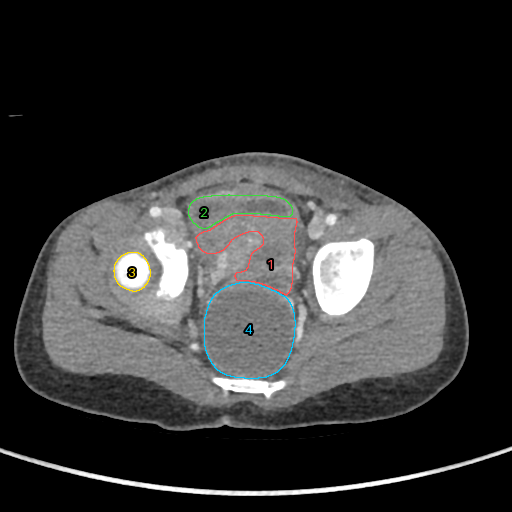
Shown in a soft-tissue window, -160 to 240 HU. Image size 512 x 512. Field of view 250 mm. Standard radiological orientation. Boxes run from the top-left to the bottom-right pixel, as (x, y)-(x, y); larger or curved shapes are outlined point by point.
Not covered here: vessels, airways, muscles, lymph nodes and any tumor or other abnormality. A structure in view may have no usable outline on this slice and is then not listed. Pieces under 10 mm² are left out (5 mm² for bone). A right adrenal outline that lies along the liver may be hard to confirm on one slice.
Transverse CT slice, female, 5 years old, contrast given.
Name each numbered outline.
1: large intestine
2: urinary bladder
3: right femoral head
4: rectum
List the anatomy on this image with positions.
- Right femoral head: (113, 252)-(150, 291)
- Urinary bladder: (188, 194)-(292, 228)
- Large intestine: outline (234, 215) (296, 218) (292, 283) (286, 295) (258, 282) (236, 280) (234, 276) (236, 272) (246, 269) (251, 253) (263, 243) (263, 238) (257, 231) (249, 231) (235, 237) (223, 250) (216, 253) (206, 253) (198, 247) (195, 237) (199, 233)
- Rectum: outline (239, 282) (259, 284) (278, 292) (288, 299) (294, 312) (294, 337) (289, 356) (277, 372) (266, 377) (226, 375) (214, 367) (205, 350) (204, 317) (208, 304) (220, 289)
- Uterus and cervix: (226, 233)-(261, 270)
- Other bones: outline (157, 231) (160, 231) (163, 234) (163, 238) (167, 243) (172, 244) (176, 248) (182, 250) (187, 259) (187, 276) (184, 285) (181, 291) (173, 297) (158, 294) (164, 269) (161, 261) (146, 238) (148, 234); outline (217, 378) (225, 378) (231, 380) (258, 380) (265, 382) (269, 385) (281, 382) (283, 385) (269, 395) (266, 395) (261, 392) (235, 391) (231, 389) (225, 389) (216, 382); outline (361, 239) (368, 240) (373, 246) (373, 264) (367, 288) (359, 301) (348, 311) (337, 315) (329, 314) (322, 309) (316, 296) (313, 277) (314, 259) (319, 250) (327, 244) (354, 242)
- Outer skin contour: outline (244, 152) (286, 154) (344, 174) (400, 203) (433, 232) (453, 264) (467, 312) (467, 351) (454, 378) (423, 405) (395, 417) (285, 431) (220, 428) (173, 432) (79, 411) (46, 399) (32, 390) (16, 364) (14, 333) (30, 274) (52, 231) (75, 211) (102, 198) (198, 162)